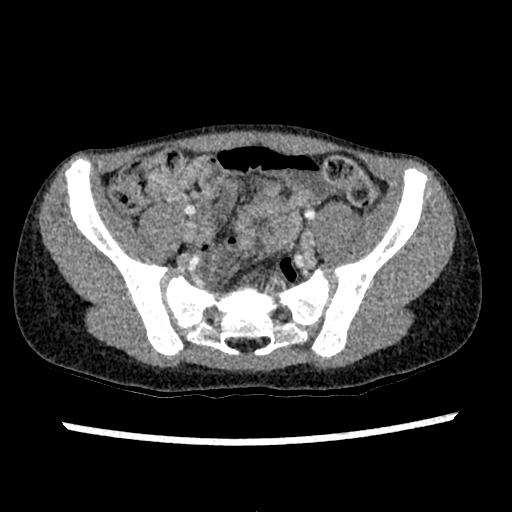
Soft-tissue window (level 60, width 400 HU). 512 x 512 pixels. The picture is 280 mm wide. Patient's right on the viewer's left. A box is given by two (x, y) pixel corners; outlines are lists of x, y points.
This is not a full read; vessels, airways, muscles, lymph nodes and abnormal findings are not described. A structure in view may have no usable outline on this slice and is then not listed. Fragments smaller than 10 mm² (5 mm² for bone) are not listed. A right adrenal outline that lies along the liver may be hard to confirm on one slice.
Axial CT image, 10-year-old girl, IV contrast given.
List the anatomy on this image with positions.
| Structure | Location |
|---|---|
| Small intestine | outline (248, 144) (266, 145) (288, 155) (315, 156) (320, 177) (335, 192) (309, 203) (301, 211) (300, 229) (287, 247) (266, 255) (241, 257) (212, 276) (195, 246) (197, 209) (192, 204) (163, 197) (158, 189) (180, 176) (193, 158) |
| Large intestine | outline (170, 147) (177, 148) (183, 156) (185, 161) (183, 170) (176, 177) (160, 183) (157, 187) (156, 199) (139, 212) (132, 215) (123, 213) (115, 204) (112, 194) (117, 173) (126, 164) (145, 154) (155, 153); outline (285, 254) (291, 256) (294, 267) (299, 277) (294, 284) (285, 285) (269, 276) (254, 284) (248, 283) (244, 280) (245, 273) (250, 269) (265, 264) (275, 265) (280, 258); (321, 154)-(380, 207) |
| Bones | outline (78, 159) (85, 160) (90, 165) (90, 191) (96, 211) (122, 251) (143, 264) (167, 269) (159, 281) (162, 303) (170, 325) (182, 344) (182, 348) (173, 355) (161, 353) (151, 344) (121, 272) (81, 232) (72, 217) (65, 173); outline (318, 269) (329, 288) (321, 314) (312, 324) (296, 324) (306, 332) (304, 340) (277, 347) (267, 354) (255, 353) (270, 343) (271, 339) (266, 335) (227, 337) (224, 343) (236, 350) (236, 354) (188, 339) (188, 333) (195, 326) (182, 327) (178, 324) (165, 295) (170, 280) (179, 276) (190, 285) (212, 294) (217, 302) (233, 292) (250, 288) (272, 299) (275, 307) (267, 315) (273, 325) (294, 324) (292, 311) (280, 301) (279, 295) (307, 281) with a hole (212, 304) (225, 313) (222, 332) (213, 330) (201, 320) (202, 311); outline (410, 168) (427, 177) (417, 225) (405, 243) (373, 275) (347, 329) (343, 348) (328, 357) (322, 356) (312, 346) (322, 330) (326, 310) (338, 286) (334, 271) (342, 265) (363, 259) (382, 240) (402, 198) (404, 172) |
| Skin surface | outline (251, 123) (302, 126) (370, 148) (412, 155) (430, 164) (445, 179) (469, 223) (481, 272) (480, 310) (466, 342) (452, 355) (414, 371) (359, 387) (328, 391) (233, 389) (165, 393) (97, 379) (64, 369) (40, 357) (19, 328) (13, 301) (13, 277) (26, 216) (49, 174) (67, 157) (83, 150) (122, 146) (200, 126) |